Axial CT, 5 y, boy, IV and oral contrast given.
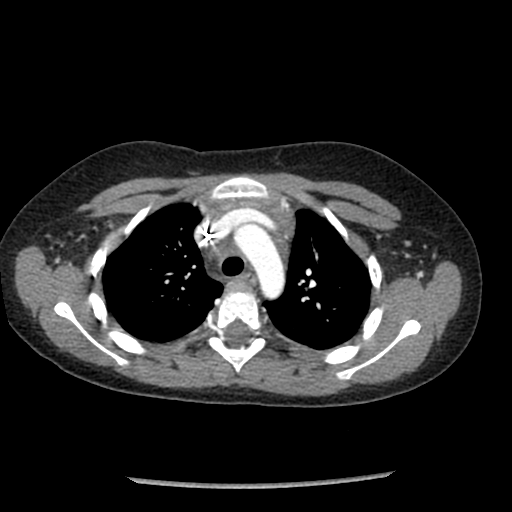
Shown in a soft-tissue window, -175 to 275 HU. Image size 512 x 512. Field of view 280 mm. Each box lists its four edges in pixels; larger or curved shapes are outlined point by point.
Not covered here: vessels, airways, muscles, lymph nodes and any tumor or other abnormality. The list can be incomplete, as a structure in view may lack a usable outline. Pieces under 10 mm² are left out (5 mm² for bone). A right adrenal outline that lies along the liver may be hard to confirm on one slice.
Structures:
Right lung: outline (178, 204) (188, 204) (197, 211) (199, 220) (191, 235) (206, 275) (218, 282) (222, 289) (203, 320) (189, 331) (166, 341) (144, 339) (125, 329) (110, 309) (104, 292) (104, 268) (110, 255) (140, 224) (157, 211)
Thymus: left=220, top=199, right=259, bottom=210
Vertebral canal: left=224, top=322, right=250, bottom=346
Esophagus: left=241, top=272, right=257, bottom=286
Left lung: outline (301, 210) (311, 212) (333, 228) (363, 265) (369, 279) (367, 310) (357, 328) (350, 337) (329, 347) (313, 347) (283, 333) (274, 324) (265, 305) (279, 299) (286, 290) (296, 237) (297, 212) with a hole (309, 233) (320, 253) (317, 264) (311, 252) with a hole (307, 267) (312, 269) (311, 276) (318, 284) (305, 292) (297, 282) (305, 276) (303, 271)
Bone: outline (61, 301) (66, 303) (70, 307) (76, 320) (95, 341) (110, 352) (126, 360) (127, 363) (121, 365) (119, 364) (113, 357) (94, 344) (72, 321) (56, 313) (54, 307) (57, 303); left=88, top=293, right=106, bottom=323; left=90, top=245, right=108, bottom=275; outline (116, 330) (133, 338) (143, 351) (141, 353) (129, 352) (120, 347) (109, 336) (111, 332); outline (147, 207) (149, 207) (149, 209) (145, 216) (128, 233) (126, 233) (124, 229) (131, 220) (140, 210); outline (211, 337) (223, 338) (221, 342) (224, 347) (229, 350) (239, 350) (242, 347) (246, 350) (251, 345) (252, 342) (258, 338) (262, 338) (264, 342) (263, 346) (244, 362) (237, 371) (232, 363) (225, 359) (210, 345) (209, 339); left=212, top=176, right=267, bottom=200; outline (236, 292) (245, 293) (253, 297) (257, 307) (257, 321) (259, 323) (259, 326) (254, 329) (237, 316) (224, 327) (220, 328) (222, 332) (220, 334) (217, 330) (214, 329) (214, 327) (216, 327) (218, 323) (218, 313) (220, 306) (228, 295); outline (324, 208) (327, 208) (342, 225) (347, 233) (347, 236) (342, 234) (331, 223) (323, 211); left=326, top=346, right=358, bottom=364; outline (412, 319) (420, 325) (419, 330) (415, 334) (410, 334) (403, 337) (379, 358) (357, 369) (347, 379) (340, 378) (337, 375) (338, 372) (363, 364) (383, 351) (397, 337) (404, 324) (408, 320); left=363, top=309, right=381, bottom=339; left=367, top=256, right=381, bottom=287
Body surface (skin): outline (144, 140) (200, 150) (336, 141) (370, 148) (401, 164) (445, 200) (475, 244) (481, 269) (481, 303) (475, 329) (465, 349) (441, 374) (419, 387) (377, 401) (335, 407) (208, 404) (147, 397) (100, 387) (54, 365) (17, 334) (8, 317) (1, 299) (1, 232) (33, 196) (75, 163) (109, 146)